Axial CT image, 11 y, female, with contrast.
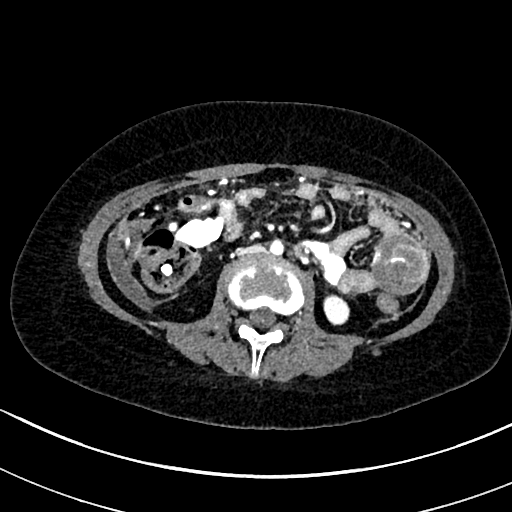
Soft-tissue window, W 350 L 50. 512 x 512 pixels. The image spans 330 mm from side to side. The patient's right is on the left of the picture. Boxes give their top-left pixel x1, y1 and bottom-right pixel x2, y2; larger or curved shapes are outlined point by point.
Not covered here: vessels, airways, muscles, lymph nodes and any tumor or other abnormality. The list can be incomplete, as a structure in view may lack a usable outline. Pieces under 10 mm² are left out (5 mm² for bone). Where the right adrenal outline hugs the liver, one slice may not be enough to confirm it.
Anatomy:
| Organ or tissue | Where |
|---|---|
| Spinal canal | x1=250 y1=310 x2=274 y2=328 |
| Small intestine | outline [253, 187, 264, 188, 266, 192, 263, 197, 255, 198, 249, 206, 236, 209, 238, 219, 244, 223, 244, 228, 241, 235, 233, 241, 227, 242, 218, 238, 204, 247, 196, 248, 177, 240, 174, 232, 166, 224, 169, 216, 192, 212, 203, 206, 208, 197, 232, 199, 238, 190]; x1=296 y1=183 x2=317 y2=199; outline [375, 208, 386, 212, 424, 247, 428, 261, 427, 276, 417, 289, 402, 295, 393, 295, 380, 288, 355, 294, 340, 293, 325, 280, 316, 257, 299, 243, 302, 240, 330, 242, 352, 228, 365, 225, 369, 235, 356, 241, 343, 258, 350, 269, 368, 270, 374, 257, 374, 247, 382, 235, 367, 221, 370, 211]; x1=311 y1=205 x2=324 y2=219; x1=330 y1=186 x2=349 y2=201; about 40.9 cm² on this slice |
| Large intestine | outline [159, 227, 170, 230, 178, 242, 193, 247, 200, 256, 199, 265, 189, 279, 176, 291, 168, 293, 156, 292, 144, 282, 140, 272, 141, 266, 137, 260, 137, 253, 143, 238]; x1=178 y1=194 x2=206 y2=212; x1=376 y1=292 x2=398 y2=313; about 15.6 cm² on this slice |
| Left kidney | x1=324 y1=295 x2=349 y2=325; about 2.6 cm² on this slice |
| Skeleton | outline [250, 267, 254, 269, 253, 275, 249, 276, 245, 274, 239, 279, 239, 296, 243, 301, 258, 296, 268, 296, 275, 300, 286, 302, 292, 293, 288, 283, 288, 275, 290, 275, 301, 287, 303, 296, 302, 304, 291, 313, 279, 313, 265, 305, 255, 308, 245, 308, 236, 304, 228, 292, 228, 281, 233, 276, 236, 276, 240, 272]; outline [242, 325, 245, 325, 253, 329, 260, 335, 276, 330, 281, 331, 283, 335, 279, 341, 270, 343, 264, 349, 259, 361, 259, 366, 256, 371, 252, 370, 251, 344, 245, 338, 242, 337, 238, 331]; x1=275 y1=267 x2=281 y2=273 |
| Outer skin contour | outline [222, 100, 304, 102, 346, 108, 390, 122, 413, 134, 437, 153, 477, 204, 510, 287, 510, 343, 496, 363, 476, 380, 401, 411, 358, 423, 294, 431, 236, 429, 158, 415, 94, 393, 39, 364, 23, 346, 14, 328, 10, 291, 16, 262, 47, 204, 87, 158, 121, 132, 162, 112] |